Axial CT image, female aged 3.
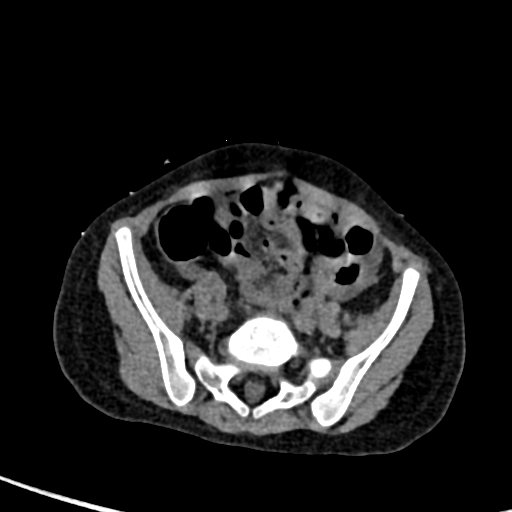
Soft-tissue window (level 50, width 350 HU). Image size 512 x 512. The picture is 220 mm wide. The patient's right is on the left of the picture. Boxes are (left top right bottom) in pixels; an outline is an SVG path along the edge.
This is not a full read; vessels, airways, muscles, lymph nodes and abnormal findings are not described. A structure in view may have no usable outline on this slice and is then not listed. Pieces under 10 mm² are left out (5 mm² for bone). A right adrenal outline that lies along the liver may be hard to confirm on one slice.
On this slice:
Small intestine at outline M257 183L281 186L313 198L370 230L382 250L381 270L375 281L347 300L315 295L307 275L281 265L260 244L263 238L269 237L285 249L287 236L264 227L251 213L245 222L247 242L266 272L257 273L243 265L234 253L229 230L215 216L217 205L213 195Z. Large intestine: outline M205 195L213 200V216L226 229L231 238L232 255L241 266L257 275H265L281 267L309 279L311 292L295 311H271L242 299L236 276L218 261L209 241L198 263L210 272L199 279L181 278L175 266L163 256L154 234L153 223L157 214L173 203L191 206L196 197Z. Skeleton at outline M123 227L129 230L137 275L147 299L158 317L182 343L184 367L194 383L191 398L182 405H178L166 389L153 334L125 279L116 238V232Z; outline M202 356L215 366H233L237 369V371L228 380L226 387L247 408V413L245 415L241 414L227 401L216 399L213 393L202 384L196 373V364Z; (229 317 296 365); outline M307 381L313 383L314 389L311 394L302 402L296 403L289 407H277L257 417L254 415V410L256 408L275 397L280 392L282 382H286L291 386H300Z; (311 360 330 377); outline M409 268L415 270L419 275L401 323L361 377L341 416L328 425H322L312 411V403L333 386L342 366L350 358L368 348L385 331L398 304L404 273Z. The outer skin contour is at outline M250 142L300 148L341 162L371 185L419 231L443 257L455 277L465 326V353L459 382L439 422L400 450L373 456H309L219 444L171 429L109 416L86 402L60 367L53 341L54 311L68 258L84 230L109 206L175 166L215 148Z.